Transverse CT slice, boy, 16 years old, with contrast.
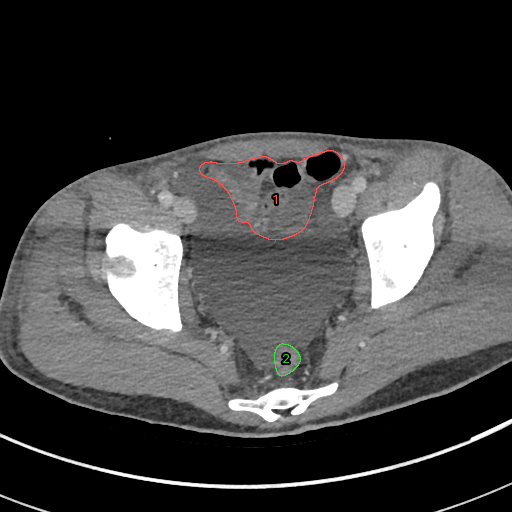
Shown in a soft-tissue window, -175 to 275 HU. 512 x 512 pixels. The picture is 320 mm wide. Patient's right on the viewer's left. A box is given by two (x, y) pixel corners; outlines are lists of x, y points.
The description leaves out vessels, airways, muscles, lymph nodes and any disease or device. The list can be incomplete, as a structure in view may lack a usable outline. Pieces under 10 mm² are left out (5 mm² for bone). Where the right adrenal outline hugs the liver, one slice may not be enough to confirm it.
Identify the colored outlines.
1: small intestine
2: rectum
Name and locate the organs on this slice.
[{"structure": "small intestine", "location": ["outline (326, 150) (337, 152) (343, 159) (344, 168) (336, 178) (316, 189) (305, 227) (283, 239) (268, 239) (255, 233) (247, 222) (238, 221) (227, 191) (199, 171) (201, 164) (210, 161) (237, 163) (266, 156) (277, 163) (298, 162)"]},
{"structure": "rectum", "location": ["(274, 343)-(300, 376)"]},
{"structure": "skeleton", "location": ["outline (119, 223) (140, 232) (157, 229) (179, 237) (182, 245) (177, 283) (180, 330) (156, 329) (143, 324) (132, 317) (110, 291) (108, 271) (116, 276) (130, 276) (124, 269) (130, 272) (135, 270) (125, 257) (110, 258) (106, 252) (106, 237)", "outline (334, 383) (337, 384) (337, 387) (333, 393) (315, 399) (299, 414) (293, 414) (291, 412) (298, 405) (297, 403) (285, 408) (272, 408) (271, 411) (279, 416) (272, 422) (269, 422) (259, 414) (252, 411) (233, 410) (228, 405) (231, 400) (235, 399) (256, 400) (261, 396) (280, 388) (315, 390)", "outline (428, 182) (434, 183) (440, 194) (432, 221) (432, 254) (419, 279) (405, 295) (373, 308) (371, 272) (362, 224) (371, 216) (404, 207) (421, 193)"]},
{"structure": "outer skin contour", "location": ["outline (274, 131) (440, 142) (472, 154) (510, 184) (510, 365) (447, 395) (382, 415) (300, 435) (251, 439) (196, 433) (80, 407) (38, 389) (1, 364) (1, 283) (26, 226) (48, 199) (70, 183) (102, 168) (223, 136)"]}]